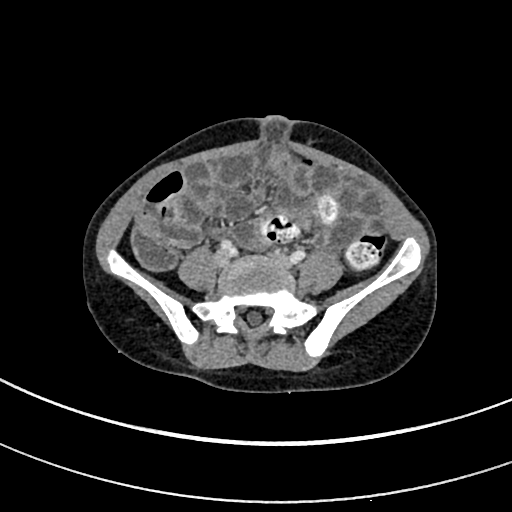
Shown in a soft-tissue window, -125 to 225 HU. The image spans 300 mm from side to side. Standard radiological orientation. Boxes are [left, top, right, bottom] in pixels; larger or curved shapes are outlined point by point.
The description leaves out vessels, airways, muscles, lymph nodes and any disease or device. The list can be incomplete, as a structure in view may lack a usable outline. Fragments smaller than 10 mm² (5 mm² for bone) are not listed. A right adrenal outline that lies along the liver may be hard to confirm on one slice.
Pediatric CT, axial slice, female aged 9, with contrast.
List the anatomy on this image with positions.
- Small bowel: outline 266,143 281,144 374,190 381,199 386,232 362,230 340,251 334,252 316,245 312,232 279,209 259,227 258,232 270,245 261,250 246,250 221,236 207,236 193,246 183,248 165,236 163,225 175,221 179,215 176,196 187,186 187,165 247,152 with a hole 320,191 333,194 341,205 338,221 331,228 323,226 317,216 314,197
- Large bowel: outline 177,168 181,169 184,174 184,186 174,196 177,215 174,219 161,224 160,233 178,251 179,261 171,269 150,271 137,260 133,253 130,237 132,221 148,189 163,175; outline 277,212 285,214 300,229 301,234 297,239 288,243 277,244 264,237 262,233 262,226 273,214; outline 323,193 332,196 337,201 338,204 337,217 335,222 331,225 328,225 322,221 318,211 317,197; outline 361,234 384,234 387,236 387,240 380,262 374,267 364,271 355,272 352,271 344,263 343,254 345,250
- Bone: outline 112,250 145,280 181,304 185,316 197,332 197,337 192,343 187,343 181,340 162,307 145,288 121,275 114,273 111,270 108,257; outline 281,290 287,291 298,301 310,305 315,310 314,315 303,323 286,327 284,333 274,331 274,328 270,325 274,314 274,309 271,306 256,304 235,305 233,307 235,315 233,326 236,330 234,333 218,331 219,326 213,319 203,319 193,309 197,304 217,302 224,296 231,298 264,292 272,294; outline 409,238 412,238 419,247 420,259 417,266 413,270 366,294 343,316 321,354 310,355 306,350 305,342 324,317 326,310 330,306 353,296 376,280 390,265 405,241
- Body surface (skin): outline 270,115 316,122 355,141 393,177 423,212 433,230 437,249 437,294 429,330 417,351 402,367 369,385 336,391 292,393 239,393 219,389 133,361 105,337 88,308 82,272 84,237 90,220 107,196 151,159 207,126 234,118